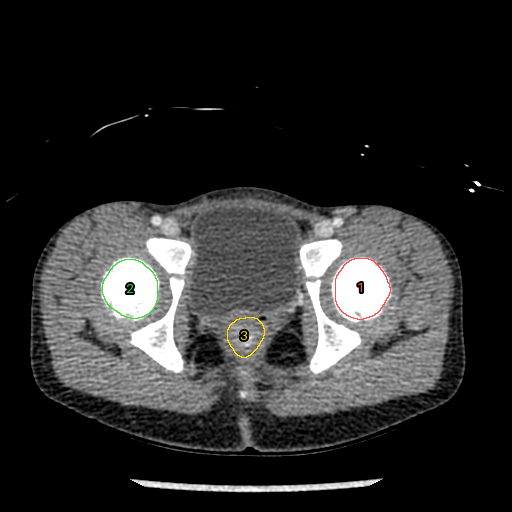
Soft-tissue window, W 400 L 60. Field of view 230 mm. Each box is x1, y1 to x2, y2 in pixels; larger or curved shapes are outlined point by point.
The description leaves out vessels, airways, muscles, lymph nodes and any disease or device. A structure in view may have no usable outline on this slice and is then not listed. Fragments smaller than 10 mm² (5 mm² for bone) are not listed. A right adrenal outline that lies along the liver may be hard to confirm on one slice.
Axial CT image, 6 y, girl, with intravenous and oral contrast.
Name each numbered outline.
1: head of the left femur
2: head of the right femur
3: rectum
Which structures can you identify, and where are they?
Head of the right femur: outline [124, 259, 135, 259, 142, 262, 153, 272, 157, 280, 155, 306, 148, 314, 142, 317, 130, 318, 121, 315, 107, 304, 102, 294, 102, 283, 109, 270, 117, 262]
Bladder: outline [242, 207, 276, 210, 297, 226, 300, 277, 296, 293, 282, 304, 218, 315, 201, 314, 191, 306, 187, 295, 195, 255, 194, 220, 209, 208]
Rectum: x1=227 y1=317 x2=264 y2=357
Head of the left femur: outline [354, 258, 373, 260, 385, 274, 390, 287, 389, 295, 380, 310, 374, 315, 363, 319, 346, 315, 339, 309, 335, 301, 336, 275, 346, 262]
Remaining bones: outline [172, 277, 178, 280, 182, 279, 184, 282, 173, 316, 172, 326, 173, 342, 182, 360, 182, 369, 177, 372, 167, 369, 142, 349, 130, 343, 132, 338, 131, 334, 133, 332, 161, 319, 169, 310, 173, 298, 170, 287, 170, 278]; x1=146 y1=238 x2=191 y2=274; x1=300 y1=240 x2=341 y2=277; outline [316, 280, 320, 281, 319, 304, 324, 314, 335, 323, 341, 324, 356, 332, 361, 341, 334, 364, 320, 372, 314, 373, 310, 369, 310, 362, 318, 343, 318, 322, 306, 282, 314, 282]
Body surface (skin): outline [230, 187, 264, 188, 328, 206, 387, 206, 416, 216, 436, 228, 450, 244, 462, 280, 465, 363, 461, 381, 452, 396, 438, 407, 359, 443, 318, 453, 269, 456, 256, 453, 210, 455, 159, 447, 111, 431, 46, 395, 34, 377, 30, 362, 30, 306, 34, 270, 52, 235, 74, 216, 108, 202, 171, 203]